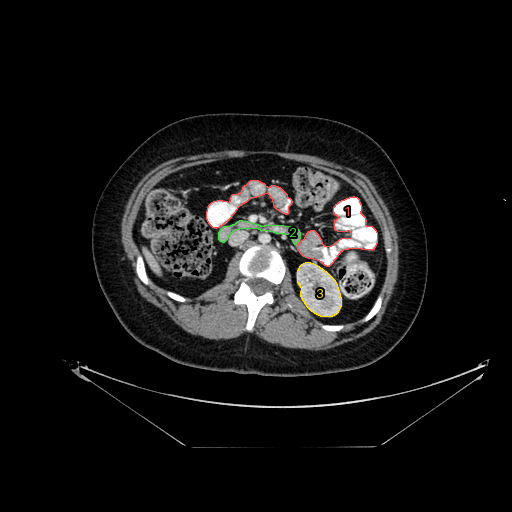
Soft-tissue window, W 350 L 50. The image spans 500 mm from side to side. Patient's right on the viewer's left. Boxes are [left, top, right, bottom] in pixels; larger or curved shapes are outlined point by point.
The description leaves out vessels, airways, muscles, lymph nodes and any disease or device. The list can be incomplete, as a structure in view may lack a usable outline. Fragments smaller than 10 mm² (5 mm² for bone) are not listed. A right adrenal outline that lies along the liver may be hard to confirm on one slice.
Transverse CT slice, female, 16 years old, with intravenous and oral contrast.
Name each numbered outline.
1: small intestine
2: duodenum
3: left kidney
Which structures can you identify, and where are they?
| Structure | Location |
|---|---|
| Large intestine | outline 159,188 171,190 193,215 199,216 206,223 212,233 211,271 204,279 180,278 173,275 152,252 151,239 141,233 146,214 146,195; outline 300,167 310,167 336,179 340,183 339,189 319,211 315,210 311,205 300,207 295,202 296,190 292,185 292,176; outline 350,251 356,252 359,258 363,261 364,260 368,264 375,276 372,288 365,295 353,299 343,293 336,274 336,267 338,263 342,261 345,258 345,255 |
| Liver | outline 144,247 158,264 160,268 159,273 155,272 148,264 142,252 |
| Small intestine | outline 250,180 258,180 268,187 271,185 280,187 292,201 288,207 288,213 285,214 276,209 270,196 265,193 250,198 240,205 231,217 222,225 216,228 212,227 206,219 208,205 217,200 228,202 231,195 239,193 242,187; outline 353,196 359,199 361,204 360,212 365,217 365,224 372,226 377,232 377,243 374,249 344,249 329,266 316,259 303,256 297,249 297,245 310,230 314,230 318,234 325,246 330,246 341,238 351,237 351,233 348,230 337,231 334,229 334,220 338,217 334,214 333,207 339,201 |
| Duodenum | outline 239,220 251,222 261,226 294,226 299,230 300,238 294,244 291,238 284,233 276,233 268,230 260,230 257,228 240,228 234,230 224,242 220,241 218,239 218,232 220,229 224,226 234,224 |
| Spinal canal | outline 254,278 260,278 269,282 269,290 264,293 259,293 255,291 251,286 251,280 |
| Left kidney | outline 305,262 310,262 319,266 335,280 341,297 341,306 336,314 332,316 320,316 311,311 302,300 300,296 301,288 297,282 297,270 299,266 |
| Skeleton | outline 139,258 141,258 143,262 145,276 147,278 146,283 140,278 136,269; [168, 292, 183, 301]; outline 242,283 248,286 250,292 257,299 258,297 266,293 270,293 273,298 273,301 271,303 266,303 262,306 255,318 251,329 249,330 246,327 248,323 247,306 245,304 237,304 234,301 234,296; outline 254,246 257,249 250,258 246,267 249,275 243,273 240,270 239,263 245,252; outline 273,251 279,254 285,268 283,277 279,283 274,283 267,278 260,277 257,275 270,267 270,262 273,257 271,253; [323, 325, 341, 331]; outline 379,298 381,300 379,309 369,319 366,319 366,317 |
| Outer skin contour | outline 224,112 293,114 341,122 372,138 392,161 423,223 427,242 427,280 421,306 412,325 380,359 350,371 301,377 211,371 182,365 144,346 117,319 102,292 92,257 92,222 102,191 120,165 161,128 183,118 |